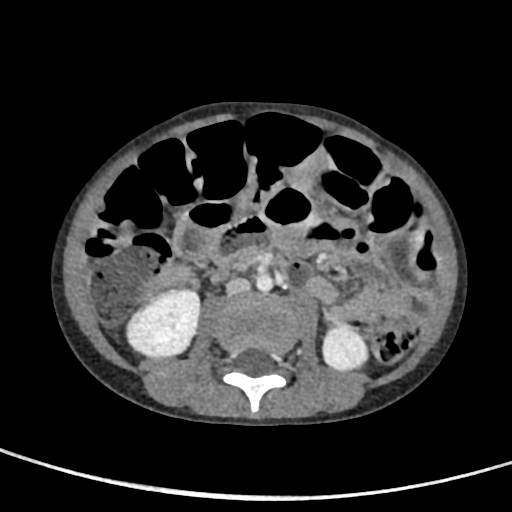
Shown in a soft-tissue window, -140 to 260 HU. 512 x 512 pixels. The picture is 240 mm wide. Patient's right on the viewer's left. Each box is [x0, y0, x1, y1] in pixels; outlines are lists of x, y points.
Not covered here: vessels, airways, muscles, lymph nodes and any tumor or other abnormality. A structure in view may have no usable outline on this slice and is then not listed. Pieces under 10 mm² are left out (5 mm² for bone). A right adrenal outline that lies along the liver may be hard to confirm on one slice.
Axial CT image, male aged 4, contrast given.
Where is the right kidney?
Outline 174,290 190,290 199,299 197,323 189,343 175,355 149,356 140,353 133,348 127,337 130,319 150,300.
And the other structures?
Large intestine: outline 268,110 293,114 319,125 324,131 321,145 302,163 291,168 286,178 250,212 234,214 239,192 225,200 199,199 188,205 170,206 165,210 159,227 140,229 141,232 158,232 165,236 171,244 174,258 195,273 199,286 161,291 139,303 119,325 106,327 101,324 88,296 82,255 86,239 96,226 101,225 96,220 96,213 107,187 139,153 155,142 218,120 235,119 244,126 249,116; outline 389,320 405,324 422,324 424,326 424,331 419,339 403,356 391,364 385,364 374,356 362,330 366,326
Small intestine: outline 334,132 369,145 391,170 408,182 422,203 434,231 434,248 441,271 441,288 431,320 409,323 387,317 373,322 337,319 323,301 287,285 277,264 278,249 275,246 227,265 218,265 207,258 184,259 175,252 173,231 187,209 205,201 230,201 234,218 254,213 288,179 290,171 312,157 326,136
Left kidney: outline 336,327 351,330 363,340 368,351 367,359 363,364 353,369 339,370 326,363 323,356 324,337 329,330
Skeleton: outline 232,372 241,373 251,378 276,374 281,376 285,380 285,384 280,387 274,387 266,390 259,399 257,410 252,411 250,399 246,393 240,387 224,381 224,376
Outer skin contour: outline 223,102 246,102 275,108 308,106 345,115 410,154 447,200 465,249 465,304 455,336 441,361 418,386 397,401 362,417 317,425 249,426 187,421 150,411 115,393 83,366 69,346 54,310 50,276 58,229 74,196 102,162 133,138 182,112